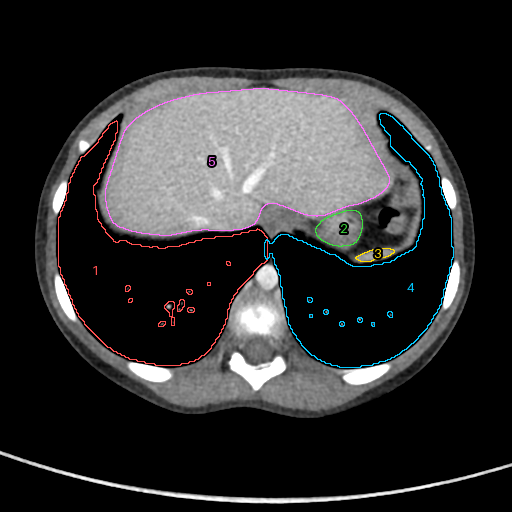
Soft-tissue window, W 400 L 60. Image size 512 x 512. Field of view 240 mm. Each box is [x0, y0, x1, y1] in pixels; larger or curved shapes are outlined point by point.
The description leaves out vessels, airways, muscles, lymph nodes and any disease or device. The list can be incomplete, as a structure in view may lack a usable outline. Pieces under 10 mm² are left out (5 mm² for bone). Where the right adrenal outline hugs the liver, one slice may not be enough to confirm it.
Axial CT, girl aged 5, with contrast.
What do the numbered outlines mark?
1: right lung
2: stomach
3: spleen
4: left lung
5: liver
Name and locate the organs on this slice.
[{"structure": "vertebral canal", "location": ["[244, 338, 272, 362]"]},
{"structure": "right lung", "location": ["outline 116,120 115,140 93,186 97,218 114,241 126,240 132,244 164,248 257,228 267,237 267,260 233,296 225,324 211,348 188,363 155,365 129,359 107,347 78,316 60,274 58,217 70,177 80,157"]},
{"structure": "left lung", "location": ["outline 380,113 392,116 402,125 433,161 451,217 453,257 441,304 427,328 413,343 385,361 360,367 339,367 311,355 292,332 282,298 280,276 272,254 267,259 264,256 264,242 267,239 271,243 278,235 288,234 335,254 353,266 389,262 416,245 424,217 422,179 410,163 390,146 390,136 380,124"]},
{"structure": "esophagus", "location": ["[263, 216, 280, 236]"]},
{"structure": "liver", "location": ["outline 253,88 322,94 340,100 355,116 383,164 389,176 387,187 373,198 325,215 307,215 268,203 261,209 255,223 242,229 202,229 159,235 131,231 112,222 106,207 105,188 123,132 136,117 159,104 193,94"]},
{"structure": "spleen", "location": ["[355, 248, 394, 261]"]},
{"structure": "stomach", "location": ["[315, 210, 362, 246]"]},
{"structure": "large bowel", "location": ["[373, 180, 410, 234]"]},
{"structure": "bone", "location": ["[53, 182, 65, 212]", "[55, 276, 75, 319]", "[79, 140, 89, 150]", "[129, 363, 170, 381]", "outline 234,353 238,353 243,358 244,361 250,366 269,364 277,357 280,357 285,365 285,368 280,373 266,380 258,389 254,389 246,379 231,368 229,362", "[238, 305, 277, 334]", "outline 383,364 387,364 389,366 388,369 379,377 366,383 349,383 343,377 347,373 346,371 370,368", "[442, 178, 456, 208]", "[444, 262, 459, 308]"]},
{"structure": "body surface (skin)", "location": ["outline 205,66 328,68 370,76 411,100 447,145 463,178 471,209 474,244 471,282 461,312 439,349 420,370 391,391 353,409 316,418 248,409 179,413 155,405 103,375 73,347 54,320 38,280 35,240 42,190 62,147 94,107 126,84 161,71"]}]